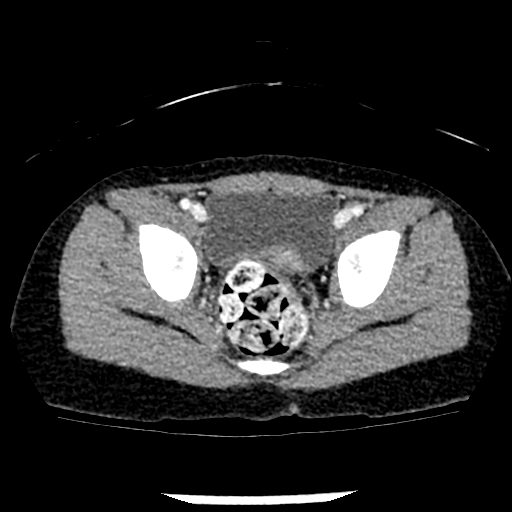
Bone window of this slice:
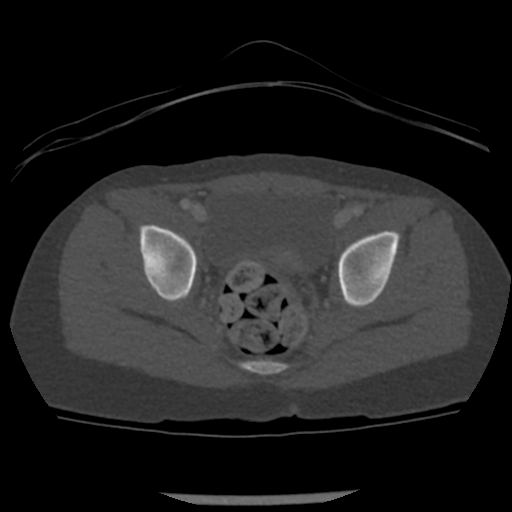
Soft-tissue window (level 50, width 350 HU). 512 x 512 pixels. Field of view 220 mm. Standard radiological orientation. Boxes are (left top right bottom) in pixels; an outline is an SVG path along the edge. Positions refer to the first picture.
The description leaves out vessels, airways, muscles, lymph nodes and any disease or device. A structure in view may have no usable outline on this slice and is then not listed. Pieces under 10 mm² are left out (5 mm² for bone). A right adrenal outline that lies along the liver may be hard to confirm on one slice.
Transverse CT slice, 3-year-old girl, IV and oral contrast given.
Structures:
| Structure | Location |
|---|---|
| Urinary bladder | outline M263 191L290 196H333L331 250L326 263L310 265L292 245L274 247L218 266L209 261L203 248L208 220L206 197L212 193Z |
| Rectum | outline M246 258H266L284 264L300 279L307 295L311 314L307 335L294 351L283 357L254 359L240 354L218 318L217 302L222 281L234 264Z |
| Uterus and cervix | outline M283 246H291L298 252L303 261L308 266V270L305 273H298L281 261L258 255L262 252Z |
| Skeleton | outline M146 224H154L179 234L193 248L197 258L195 277L184 298L174 301L164 299L147 280L139 250V227Z; (239 360 288 374); outline M384 230H393L400 236L388 280L380 294L371 303L360 307L350 305L344 301L339 286L337 275L339 257L351 243Z |
| Outer skin contour | outline M256 154L325 158L402 174L442 192L478 223L510 269L507 298L510 303L489 358L472 389L450 405L393 417L146 423L75 413L51 403L28 371L12 326L14 304L24 272L50 224L91 186L122 170Z |